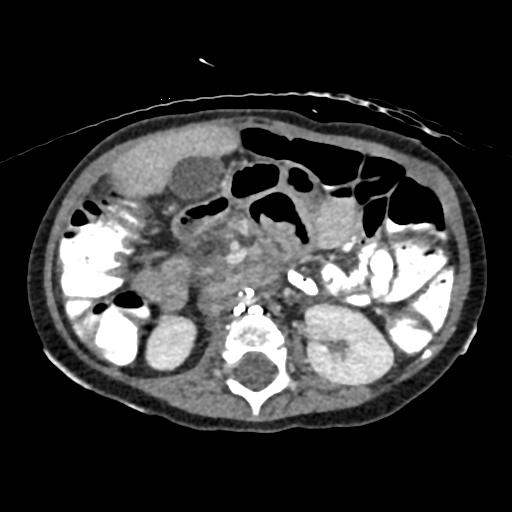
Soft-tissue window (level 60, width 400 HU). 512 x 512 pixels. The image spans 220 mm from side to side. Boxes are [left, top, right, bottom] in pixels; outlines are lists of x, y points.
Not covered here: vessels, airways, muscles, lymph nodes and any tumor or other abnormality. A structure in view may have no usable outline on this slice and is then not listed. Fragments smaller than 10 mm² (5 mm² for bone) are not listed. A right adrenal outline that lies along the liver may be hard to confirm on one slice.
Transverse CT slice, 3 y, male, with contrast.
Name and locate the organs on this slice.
Large bowel: outline 112,187 129,197 145,198 152,207 145,236 133,253 128,272 129,284 149,302 152,313 141,335 137,355 127,367 108,365 88,350 70,326 61,294 62,263 58,241 66,220 84,199 99,198; outline 247,125 263,126 287,136 304,136 361,149 365,153 357,180 354,183 326,189 300,165 253,155 240,143 239,129; outline 407,174 423,181 439,194 455,266 451,298 441,330 429,344 410,357 396,348 384,325 384,295 392,286 396,269 386,235 388,200 392,188. Liver: outline 207,125 231,127 238,135 238,145 222,154 189,153 180,156 170,165 164,185 151,193 129,195 114,183 112,165 139,142 162,134. The small bowel is at outline 369,151 395,158 407,170 388,192 384,232 393,258 393,277 387,290 373,304 342,303 329,294 313,298 299,290 289,282 283,267 258,240 246,215 238,209 229,212 202,239 188,299 180,312 162,312 132,285 130,273 136,265 162,262 178,248 170,227 174,213 218,193 238,160 294,164 328,191 355,184. Right kidney: [145, 316, 196, 370]. Gallbladder: [168, 154, 222, 199]. Duodenum: outline 258,264 273,266 279,272 278,277 262,286 252,285 244,287 218,301 208,301 200,296 200,292 206,284 221,280 244,268. The vertebral canal is at [237, 352, 274, 390]. Left kidney: outline 316,304 349,308 368,319 392,348 390,368 376,380 364,384 342,384 318,374 308,360 305,323 306,310. Bone: outline 249,314 256,314 269,319 281,334 283,338 282,347 285,351 285,372 288,378 288,383 281,390 265,399 256,412 243,396 230,388 228,382 233,380 256,392 267,387 276,378 279,372 278,367 260,351 248,351 234,363 228,363 224,358 229,327 235,321. Body surface (skin) at outline 217,107 281,108 319,120 368,122 413,134 447,163 467,191 479,219 485,246 486,290 479,320 471,341 453,364 425,391 395,412 376,421 348,427 275,432 199,430 137,411 95,393 64,374 46,354 30,312 27,269 40,222 62,183 99,141 130,122 157,114.